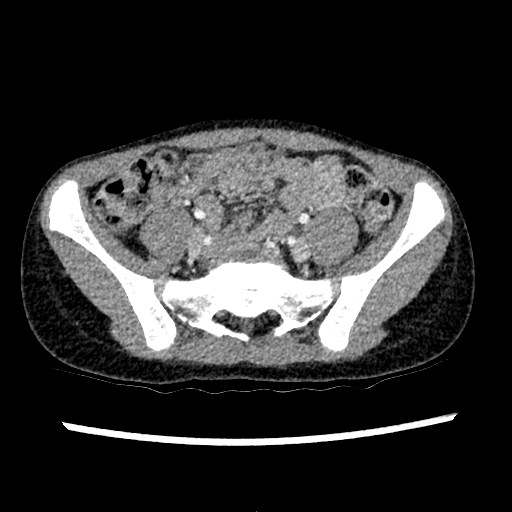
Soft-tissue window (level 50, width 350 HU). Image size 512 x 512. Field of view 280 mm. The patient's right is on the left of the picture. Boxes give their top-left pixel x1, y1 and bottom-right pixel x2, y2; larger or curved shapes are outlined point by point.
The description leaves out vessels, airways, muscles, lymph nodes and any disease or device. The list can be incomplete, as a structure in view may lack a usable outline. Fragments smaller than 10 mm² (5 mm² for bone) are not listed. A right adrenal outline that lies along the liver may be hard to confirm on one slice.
Pediatric CT, axial slice, 10-year-old female, IV contrast given.
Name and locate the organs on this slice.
| Structure | Location |
|---|---|
| Large intestine | outline [164, 149, 175, 153, 185, 170, 185, 179, 170, 193, 162, 207, 129, 229, 117, 232, 104, 226, 92, 208, 92, 200, 100, 187, 131, 161, 151, 156]; x1=344 y1=164 x2=395 y2=231 |
| Small intestine | outline [252, 142, 263, 142, 292, 153, 340, 156, 344, 161, 341, 178, 352, 205, 327, 205, 305, 211, 297, 216, 294, 229, 284, 236, 271, 235, 260, 240, 236, 242, 220, 255, 208, 257, 206, 249, 212, 235, 203, 225, 205, 211, 193, 198, 172, 196, 188, 178, 183, 159, 200, 150] |
| Skeleton | outline [67, 181, 76, 183, 84, 219, 98, 243, 120, 265, 153, 281, 154, 293, 170, 317, 170, 307, 161, 295, 169, 281, 197, 280, 229, 262, 267, 262, 280, 266, 297, 279, 328, 280, 331, 301, 321, 315, 280, 335, 276, 335, 275, 330, 284, 320, 274, 309, 266, 309, 255, 316, 237, 315, 227, 309, 213, 314, 211, 320, 215, 324, 244, 334, 246, 340, 227, 334, 218, 336, 173, 317, 173, 341, 167, 347, 155, 350, 146, 343, 143, 328, 113, 272, 74, 239, 50, 228, 52, 196]; outline [420, 182, 430, 186, 441, 201, 444, 211, 442, 219, 376, 280, 350, 328, 345, 347, 340, 350, 328, 348, 321, 341, 319, 329, 341, 293, 342, 278, 367, 272, 391, 250, 405, 227, 412, 206, 414, 188] |
| Outer skin contour | outline [226, 118, 281, 118, 315, 124, 417, 160, 441, 177, 463, 215, 474, 262, 471, 310, 460, 335, 444, 353, 417, 367, 365, 380, 324, 383, 194, 381, 150, 385, 80, 371, 58, 361, 45, 350, 26, 318, 21, 296, 20, 264, 28, 217, 47, 180, 76, 158, 188, 124] |